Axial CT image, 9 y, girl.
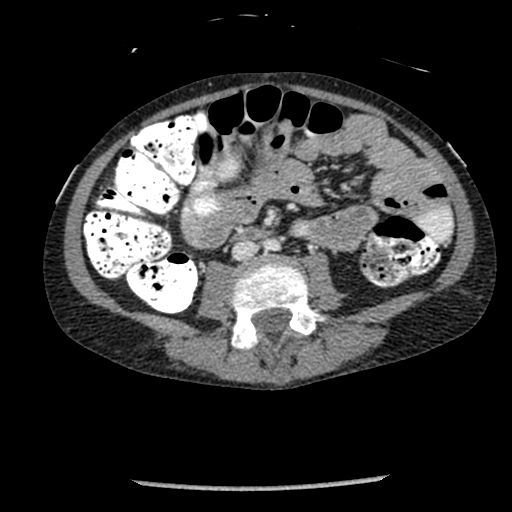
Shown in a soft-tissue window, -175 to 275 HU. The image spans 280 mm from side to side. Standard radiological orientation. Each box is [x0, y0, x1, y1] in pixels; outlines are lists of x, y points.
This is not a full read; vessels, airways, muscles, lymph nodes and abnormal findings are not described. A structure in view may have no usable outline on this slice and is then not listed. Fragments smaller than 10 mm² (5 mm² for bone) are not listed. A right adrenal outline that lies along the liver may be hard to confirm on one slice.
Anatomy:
The duodenum is at outline 249,227 273,231 274,233 259,239 243,238 236,241 229,241 230,238 238,232. Small bowel at outline 263,83 295,90 312,100 329,102 347,115 367,114 381,119 389,134 417,156 426,159 447,187 454,219 454,229 449,238 441,243 410,217 387,213 374,204 370,183 375,168 363,151 338,155 319,151 314,159 303,162 312,171 325,205 311,206 269,197 253,221 234,225 218,247 199,248 187,244 182,238 180,217 184,199 198,174 196,139 208,128 208,108 215,100; outline 360,204 374,209 377,213 377,218 354,250 327,249 309,239 291,236 288,233 291,223 295,220 317,218. The large bowel is at outline 199,109 205,111 207,125 194,140 196,171 193,180 189,184 177,185 181,196 167,213 143,211 148,222 169,231 169,249 187,253 197,273 189,305 180,312 162,312 139,297 124,276 107,278 96,270 87,254 83,223 103,189 113,185 118,157 138,130; outline 392,215 405,216 421,227 439,245 441,255 430,271 408,277 395,285 379,286 364,275 359,259 372,227. Bone at outline 267,265 276,268 286,267 299,273 306,286 307,306 313,312 323,316 324,320 316,321 314,329 308,334 303,334 290,327 292,312 289,308 281,305 264,307 253,313 250,318 256,331 256,342 247,348 237,347 232,344 233,328 237,322 237,311 234,305 235,288 241,279 249,278 251,274. Body surface (skin): outline 285,72 322,74 372,90 410,111 456,151 481,195 495,242 495,282 489,303 478,321 459,337 419,355 300,387 277,390 223,387 148,375 110,361 71,339 57,323 48,303 43,258 56,199 75,166 121,119 171,90 225,74.